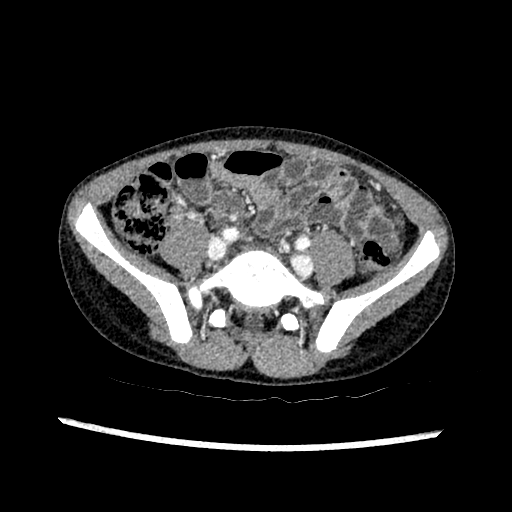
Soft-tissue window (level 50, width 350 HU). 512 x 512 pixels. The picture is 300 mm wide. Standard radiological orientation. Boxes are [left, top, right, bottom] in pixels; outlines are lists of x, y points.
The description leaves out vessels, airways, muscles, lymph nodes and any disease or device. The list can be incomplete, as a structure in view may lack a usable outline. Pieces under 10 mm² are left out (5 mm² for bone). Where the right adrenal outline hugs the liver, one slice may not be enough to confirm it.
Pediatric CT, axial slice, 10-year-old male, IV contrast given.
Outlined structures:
- Small intestine: outline 240,149 261,149 285,157 304,157 312,164 324,160 346,169 369,189 372,199 383,207 385,215 393,222 399,239 397,250 388,251 370,237 358,243 328,222 272,236 259,236 252,229 257,212 249,193 220,179 213,178 211,188 215,191 227,189 237,194 244,203 241,215 215,204 198,206 184,195 173,168 176,157 196,151 218,161; 43.8 cm²
- Large intestine: outline 156,160 168,162 173,172 166,207 166,234 156,253 143,255 127,246 120,238 113,221 112,205 119,189 132,182 140,171; outline 366,240 374,240 381,245 391,258 391,264 388,267 382,270 373,270 363,273 357,270 358,255 363,243; 17.2 cm²
- Bones: outline 88,203 91,205 106,237 125,260 141,272 173,284 177,288 191,330 191,335 186,342 181,343 172,339 164,315 152,293 135,276 90,243 76,229 75,223; outline 249,251 262,251 276,258 304,287 321,294 323,303 315,302 307,307 296,295 286,294 275,303 250,306 235,298 225,286 215,285 201,293 199,307 192,304 188,294 191,288 199,287 236,257; [209, 309, 225, 327]; [281, 313, 298, 329]; outline 427,231 432,233 438,246 439,253 437,257 360,311 346,328 334,349 328,352 319,350 316,345 316,339 334,303 342,299 363,295 387,283 409,261
- Skin surface: outline 230,126 293,128 328,136 385,163 413,182 440,207 449,222 455,249 449,294 441,313 426,333 396,360 372,373 342,381 294,386 254,385 194,375 147,361 112,344 84,317 68,289 58,248 62,210 72,190 93,172 126,156 168,140